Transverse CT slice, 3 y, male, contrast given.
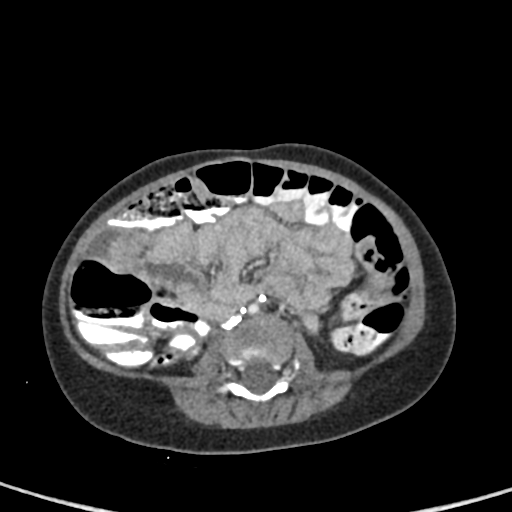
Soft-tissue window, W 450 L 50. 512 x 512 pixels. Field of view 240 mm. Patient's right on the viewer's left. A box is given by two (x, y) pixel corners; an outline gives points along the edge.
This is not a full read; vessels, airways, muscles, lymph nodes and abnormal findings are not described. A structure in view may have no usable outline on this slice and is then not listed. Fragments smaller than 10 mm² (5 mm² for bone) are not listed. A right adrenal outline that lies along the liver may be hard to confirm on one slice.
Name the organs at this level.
Large bowel, small bowel and vertebral canal.
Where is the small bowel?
Outline (101, 227) (112, 229) (126, 229) (134, 231) (126, 236) (119, 246) (117, 252) (118, 266) (116, 268) (102, 257) (96, 255) (82, 254) (84, 246) (89, 237) (97, 229); outline (296, 201) (301, 202) (303, 224) (314, 228) (331, 224) (348, 236) (352, 243) (353, 273) (349, 283) (330, 290) (330, 299) (320, 310) (315, 333) (302, 325) (287, 301) (261, 292) (214, 326) (202, 341) (187, 330) (160, 330) (150, 334) (145, 317) (148, 306) (152, 302) (178, 304) (185, 298) (169, 286) (151, 284) (135, 271) (152, 234) (185, 221) (194, 226) (217, 224) (248, 204) (269, 208) (274, 204).
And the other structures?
Large bowel: outline (85, 257) (99, 258) (116, 271) (131, 272) (152, 286) (167, 287) (179, 293) (183, 298) (178, 302) (151, 301) (144, 310) (153, 348) (160, 353) (174, 335) (190, 333) (201, 346) (200, 355) (176, 365) (131, 370) (114, 365) (91, 349) (74, 329) (67, 298) (71, 272); outline (230, 159) (266, 162) (327, 177) (362, 195) (383, 211) (397, 231) (412, 280) (407, 311) (389, 340) (361, 357) (337, 351) (332, 346) (330, 332) (342, 319) (342, 298) (363, 283) (367, 271) (354, 256) (353, 242) (346, 233) (331, 222) (315, 226) (303, 221) (300, 199) (274, 202) (268, 206) (250, 202) (240, 205) (215, 223) (196, 225) (184, 219) (157, 231) (147, 231) (149, 239) (137, 266) (129, 268) (122, 265) (119, 251) (123, 242) (143, 230) (105, 225) (112, 215) (141, 194) (183, 176) (193, 168)
Vertebral canal: (243, 363)-(275, 393)
Bone: outline (279, 381) (284, 381) (287, 383) (286, 389) (265, 400) (249, 399) (240, 395) (236, 395) (228, 388) (222, 389) (227, 384) (236, 383) (243, 386) (252, 394) (261, 396) (269, 391)
Body surface (skin): outline (287, 143) (324, 148) (362, 166) (395, 192) (431, 235) (447, 270) (455, 301) (453, 344) (435, 382) (405, 410) (350, 435) (322, 443) (256, 453) (191, 455) (165, 451) (121, 439) (87, 421) (58, 384) (42, 330) (46, 280) (61, 245) (74, 225) (112, 186) (158, 159) (196, 151) (249, 152)